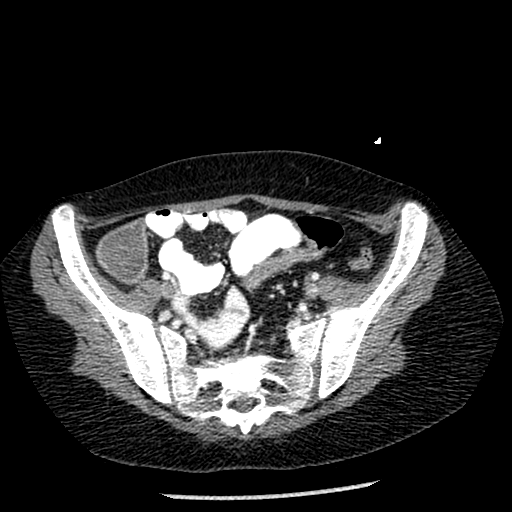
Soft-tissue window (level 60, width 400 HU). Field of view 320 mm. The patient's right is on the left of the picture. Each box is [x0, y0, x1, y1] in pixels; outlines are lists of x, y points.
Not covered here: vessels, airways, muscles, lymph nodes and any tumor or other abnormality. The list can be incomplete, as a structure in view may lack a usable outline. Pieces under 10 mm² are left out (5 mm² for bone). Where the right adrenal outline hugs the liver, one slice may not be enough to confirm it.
Pediatric CT, axial slice, 12-year-old female, IV and oral contrast given.
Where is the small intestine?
Outline 158,208 188,214 232,208 243,211 250,221 278,213 288,217 303,238 299,246 279,249 245,275 236,276 229,256 234,236 223,224 211,223 202,231 185,224 177,231 183,248 200,262 209,265 218,261 225,268 218,285 209,292 193,294 187,300 188,305 199,316 208,316 222,304 232,284 249,303 251,311 247,323 225,347 210,347 173,309 178,278 160,265 158,250 161,238 145,220 149,211.
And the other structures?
Large intestine: outline 138,218 143,218 145,224 148,269 140,282 127,286 108,274 97,263 95,251 104,233; outline 304,213 327,216 340,222 345,231 340,243 325,257 317,261 297,265 264,281 252,291 245,289 239,281 255,267 282,250 301,248 306,244 306,239 294,222 296,215; [347, 246, 374, 270]
Bones: outline 61,206 67,206 73,212 74,228 83,258 108,299 122,309 140,313 151,320 166,364 170,403 157,400 136,383 129,372 121,346 105,318 68,275 52,220 52,215; outline 408,203 415,204 427,217 420,252 407,275 368,324 352,369 339,386 325,397 319,396 323,332 318,352 310,362 313,380 306,392 308,397 293,412 274,411 262,423 253,423 246,433 238,424 227,425 218,416 196,419 182,413 172,392 172,368 160,336 161,326 185,340 186,353 179,371 194,384 197,376 193,369 212,368 214,366 208,362 222,365 221,360 229,363 258,355 298,360 303,356 296,355 292,349 288,329 292,330 295,327 292,324 298,320 301,326 322,318 327,326 331,319 328,311 358,307 373,293 394,257 402,209 with a hole 243,391 258,397 260,403 247,413 228,409 226,404
Skin surface: outline 251,150 294,150 334,158 411,186 431,200 479,263 497,296 501,324 489,359 465,401 451,415 399,443 354,459 303,469 209,474 162,471 110,462 72,433 32,379 1,297 1,259 39,215 64,196 102,188 183,158